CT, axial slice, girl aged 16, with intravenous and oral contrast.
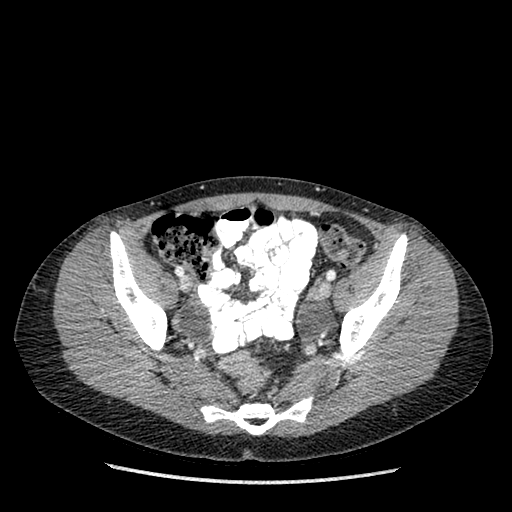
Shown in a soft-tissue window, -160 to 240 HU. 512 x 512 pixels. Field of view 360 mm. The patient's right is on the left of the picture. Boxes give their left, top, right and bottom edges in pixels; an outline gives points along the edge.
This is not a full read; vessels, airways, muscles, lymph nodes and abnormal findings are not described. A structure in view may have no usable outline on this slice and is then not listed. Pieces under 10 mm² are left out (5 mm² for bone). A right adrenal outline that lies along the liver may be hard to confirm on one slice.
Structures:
Small intestine at outline (247, 204) (261, 204) (310, 222) (317, 233) (314, 259) (293, 308) (293, 336) (290, 339) (260, 335) (234, 349) (218, 352) (212, 341) (212, 317) (198, 287) (213, 276) (213, 258) (220, 246) (216, 233) (220, 216) (227, 210). Large intestine: outline (173, 211) (209, 214) (215, 220) (213, 234) (218, 244) (210, 256) (211, 276) (207, 281) (195, 280) (181, 265) (167, 264) (159, 257) (154, 248) (150, 237) (150, 226) (153, 220); outline (244, 349) (248, 350) (256, 360) (256, 364) (249, 369) (231, 377) (220, 370) (216, 365) (217, 360) (223, 356); outline (326, 221) (339, 224) (349, 235) (365, 243) (366, 251) (359, 263) (349, 268) (343, 268) (336, 265) (326, 255) (321, 246) (318, 235) (320, 225). Rectum at outline (258, 367) (267, 368) (270, 371) (269, 377) (256, 391) (249, 394) (243, 394) (236, 387) (236, 381) (244, 374). The gonads (ovaries) are at outline (192, 298) (197, 299) (204, 306) (211, 321) (212, 336) (211, 350) (209, 352) (202, 352) (192, 347) (181, 336) (176, 326) (176, 312) (178, 308); outline (311, 295) (320, 296) (328, 302) (333, 312) (333, 321) (328, 333) (324, 338) (316, 341) (304, 341) (298, 333) (296, 326) (296, 313) (303, 300). Skeleton: outline (113, 232) (120, 237) (124, 244) (138, 287) (150, 299) (159, 304) (165, 313) (167, 321) (165, 339) (159, 349) (151, 348) (138, 335) (116, 297) (110, 253) (110, 235); outline (309, 397) (311, 397) (311, 407) (303, 422) (290, 419) (280, 420) (260, 434) (250, 433) (237, 425) (233, 420) (221, 418) (212, 422) (207, 422) (201, 411) (203, 406) (214, 406) (227, 412) (235, 412) (244, 404) (258, 403) (270, 405) (274, 412) (278, 414) with a hole (245, 417) (267, 417) (268, 419) (260, 426) (256, 426) (246, 422) (243, 419); outline (402, 235) (406, 237) (407, 245) (400, 270) (397, 300) (381, 319) (366, 343) (355, 353) (348, 356) (342, 351) (340, 343) (344, 317) (351, 308) (368, 298) (376, 289) (394, 243). The outer skin contour is at outline (229, 176) (276, 176) (322, 184) (403, 213) (428, 229) (469, 274) (489, 316) (491, 353) (468, 395) (442, 413) (374, 445) (329, 457) (277, 462) (213, 461) (163, 453) (98, 429) (51, 403) (32, 379) (15, 337) (22, 299) (44, 259) (76, 229) (104, 212) (186, 184).